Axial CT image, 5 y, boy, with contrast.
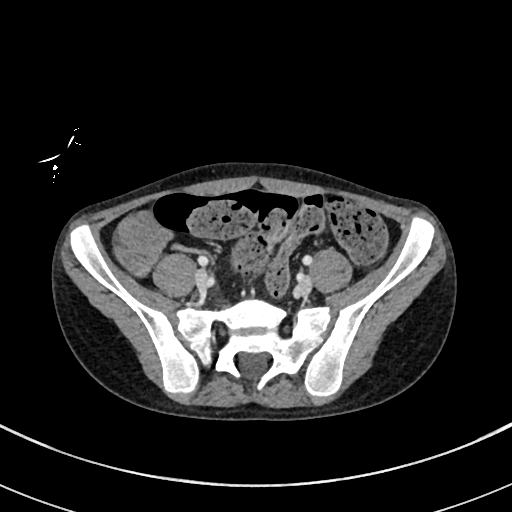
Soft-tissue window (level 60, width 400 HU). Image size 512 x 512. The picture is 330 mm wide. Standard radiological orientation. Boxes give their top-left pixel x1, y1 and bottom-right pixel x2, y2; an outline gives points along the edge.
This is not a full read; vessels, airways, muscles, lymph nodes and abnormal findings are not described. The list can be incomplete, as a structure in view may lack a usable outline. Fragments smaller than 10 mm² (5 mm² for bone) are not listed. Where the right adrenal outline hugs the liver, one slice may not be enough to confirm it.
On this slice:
| Organ or tissue | Where |
|---|---|
| Small intestine | outline [140, 210, 148, 211, 151, 218, 160, 228, 174, 235, 167, 242, 149, 272, 143, 277, 136, 277, 119, 263, 114, 252, 120, 245, 117, 234, 119, 226, 128, 216] |
| Large intestine | outline [243, 188, 292, 194, 300, 201, 304, 196, 318, 192, 324, 197, 338, 195, 359, 202, 376, 211, 385, 222, 387, 246, 373, 263, 353, 263, 332, 233, 325, 208, 323, 231, 306, 235, 291, 253, 288, 258, 289, 286, 281, 297, 276, 298, 268, 291, 263, 273, 247, 277, 232, 268, 230, 253, 237, 237, 222, 240, 165, 229, 155, 221, 151, 212, 154, 199, 166, 192, 217, 195]; outline [173, 243, 177, 243, 187, 248, 197, 248, 206, 250, 213, 257, 214, 263, 212, 264, 210, 258, 203, 253, 171, 250, 170, 245] |
| Skeleton | outline [83, 225, 89, 228, 103, 260, 121, 286, 140, 303, 161, 312, 169, 322, 173, 334, 194, 359, 197, 366, 197, 381, 191, 391, 172, 392, 165, 388, 157, 350, 140, 317, 123, 299, 99, 282, 76, 257, 71, 246, 70, 234]; outline [246, 300, 262, 301, 285, 312, 272, 329, 281, 340, 292, 337, 301, 310, 317, 307, 329, 309, 329, 321, 319, 334, 321, 341, 315, 342, 316, 345, 307, 353, 299, 368, 294, 373, 276, 374, 261, 388, 258, 384, 274, 363, 268, 351, 236, 352, 232, 361, 239, 375, 235, 376, 216, 369, 220, 351, 236, 333, 224, 321, 214, 319, 211, 322, 210, 335, 206, 339, 209, 349, 206, 363, 178, 329, 177, 313, 180, 310, 191, 308, 218, 312]; outline [416, 217, 429, 222, 434, 230, 425, 255, 364, 314, 347, 351, 339, 387, 328, 395, 313, 395, 305, 383, 312, 358, 330, 336, 340, 310, 363, 299, 385, 279, 397, 261, 412, 220] |
| Outer skin contour | outline [222, 162, 271, 162, 317, 170, 384, 194, 413, 200, 437, 217, 449, 238, 455, 260, 455, 308, 441, 351, 410, 387, 382, 403, 340, 415, 293, 421, 222, 421, 174, 416, 129, 403, 103, 387, 80, 364, 64, 338, 52, 297, 52, 257, 63, 227, 86, 206, 178, 172] |